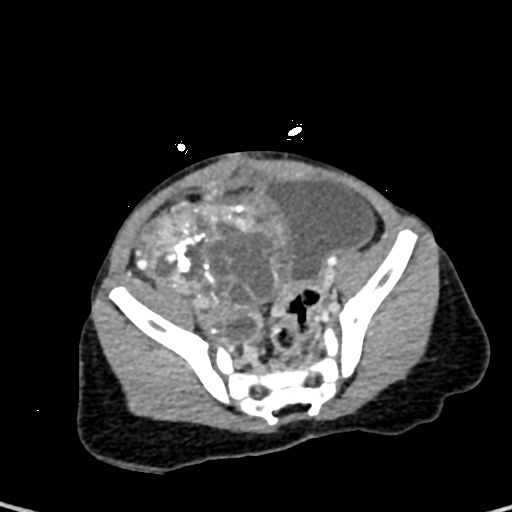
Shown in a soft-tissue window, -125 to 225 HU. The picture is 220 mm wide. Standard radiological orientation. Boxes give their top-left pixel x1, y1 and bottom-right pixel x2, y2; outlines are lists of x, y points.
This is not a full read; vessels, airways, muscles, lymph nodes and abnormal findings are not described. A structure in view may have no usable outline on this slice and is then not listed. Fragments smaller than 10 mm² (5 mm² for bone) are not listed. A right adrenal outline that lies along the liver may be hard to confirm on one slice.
Axial CT, female aged 2, contrast given.
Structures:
[{"structure": "bladder", "location": ["outline [310, 177, 337, 180, 353, 189, 373, 213, 376, 228, 363, 246, 332, 253, 320, 281, 291, 282, 286, 277, 291, 248, 288, 228, 281, 214, 260, 193, 260, 184, 264, 178]"], "area": "area 14.2 cm²"},
{"structure": "large bowel", "location": ["outline [287, 283, 317, 285, 324, 293, 320, 308, 310, 319, 311, 333, 299, 353, 292, 357, 279, 352, 270, 339, 270, 333, 276, 319, 270, 308, 281, 288]"], "area": "area 5.2 cm²"},
{"structure": "bone", "location": ["outline [117, 287, 123, 287, 149, 310, 175, 326, 195, 334, 208, 345, 206, 352, 210, 365, 223, 383, 228, 397, 227, 402, 216, 398, 206, 389, 183, 357, 149, 336, 124, 313, 109, 296, 111, 291]", "outline [219, 348, 229, 355, 235, 372, 243, 375, 265, 376, 276, 372, 306, 371, 307, 374, 300, 385, 303, 388, 312, 389, 319, 388, 325, 381, 320, 371, 310, 368, 330, 358, 337, 368, 337, 377, 333, 382, 335, 391, 321, 404, 316, 414, 308, 413, 312, 406, 309, 402, 290, 402, 271, 411, 272, 416, 277, 420, 270, 424, 265, 418, 242, 409, 240, 404, 244, 397, 236, 399, 230, 394, 228, 378, 217, 364] with a hole [249, 385, 265, 385, 273, 391, 261, 401, 256, 401, 246, 396]", "x1=324 y1=329 x2=337 y2=355", "outline [407, 229, 416, 235, 407, 263, 393, 287, 372, 314, 364, 333, 359, 359, 352, 372, 345, 377, 342, 374, 340, 314, 346, 303, 368, 282, 383, 263, 398, 234]"]},
{"structure": "body surface (skin)", "location": ["outline [250, 150, 289, 151, 334, 165, 364, 180, 420, 218, 449, 257, 481, 320, 489, 344, 486, 369, 476, 384, 454, 397, 431, 420, 400, 433, 339, 433, 264, 455, 211, 461, 167, 473, 133, 471, 105, 463, 86, 449, 77, 427, 80, 335, 102, 261, 125, 218, 160, 182, 198, 160]"]}]